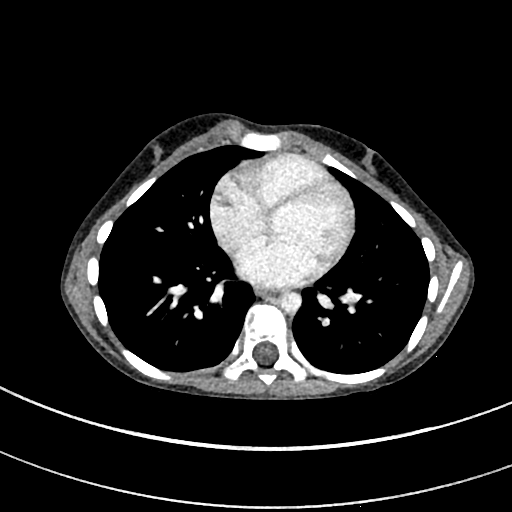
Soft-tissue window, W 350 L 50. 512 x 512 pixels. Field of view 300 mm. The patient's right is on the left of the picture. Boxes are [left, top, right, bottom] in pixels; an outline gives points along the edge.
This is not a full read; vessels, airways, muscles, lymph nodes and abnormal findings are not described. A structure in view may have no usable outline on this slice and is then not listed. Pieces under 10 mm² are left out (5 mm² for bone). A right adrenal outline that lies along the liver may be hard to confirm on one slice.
Axial CT image, girl aged 9, with contrast.
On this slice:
Spinal canal: outline 262,341 268,341 273,343 278,351 277,359 269,365 262,365 258,363 254,359 252,354 254,346. Right lung at outline 221,146 239,146 256,154 242,158 230,167 215,183 209,199 209,224 215,242 231,265 233,277 218,281 208,302 222,303 227,282 243,282 251,289 254,299 245,312 231,350 218,363 187,371 162,369 131,351 114,332 98,285 102,249 116,221 159,178 186,158 with a hole 153,275 159,276 162,282 154,284 151,280 with a hole 178,283 186,285 189,290 177,306 172,310 169,308 171,298 168,296 149,315 148,311 165,295 166,289 with a hole 194,304 204,312 201,320 193,316 191,306. Left lung at outline 333,170 360,182 396,212 421,243 429,271 421,314 404,346 385,363 359,373 337,373 312,364 300,350 292,331 294,319 302,307 303,290 313,287 342,259 356,233 354,202 with a hole 349,287 363,296 353,314 337,299 with a hole 319,291 332,298 336,304 332,310 324,309 317,302 with a hole 324,316 330,319 326,327 318,319. Heart: outline 274,151 303,155 327,169 348,191 355,212 353,234 337,262 316,280 292,289 254,288 250,282 240,279 231,259 219,245 210,220 210,200 219,180 243,161. Esophagus at [258, 290, 282, 298]. The nipple region of the right breast is at [149, 139, 163, 166]. Nipple region of the left breast: outline 367,148 370,148 374,152 372,164 378,176 368,172 359,164 359,159 362,153. Skeleton at [87, 258, 98, 284]; [93, 296, 107, 325]; [97, 221, 112, 242]; outline 125,350 132,353 163,374 168,376 169,378 155,378 141,372 128,361 123,353; outline 152,178 154,178 154,180 149,187 136,200 128,205 127,201 129,197 142,184; outline 264,304 273,306 283,316 287,354 305,371 303,379 296,381 294,375 287,369 278,370 274,367 279,358 279,351 278,347 268,339 259,341 252,348 251,356 257,366 255,369 244,369 235,379 225,375 226,370 243,353 246,336 245,324 250,309 256,305; outline 248,134 275,136 279,140 279,144 275,149 267,150 259,150 248,147 242,143 244,138; [259, 374, 275, 384]; outline 292,342 295,343 295,345 306,362 316,370 322,372 342,375 360,374 377,369 382,369 383,372 377,377 365,382 348,384 334,381 323,374 317,375 313,373 308,367 301,362 293,354 291,350; outline 327,155 331,156 348,169 354,176 344,172 333,165 325,163 323,159; [391, 202, 415, 226]; outline 424,316 427,320 425,329 417,343 410,350 408,350 408,344 412,333 418,322; [422, 238, 435, 260]; [428, 276, 438, 301]; outline 458,262 461,262 461,269 459,275 442,309 438,311 438,307 448,288 453,269. Outer skin contour at outline 208,113 232,114 264,124 314,124 350,136 384,158 443,222 471,260 473,287 448,336 418,368 378,389 338,399 298,403 225,401 149,388 113,366 89,343 68,312 61,292 62,269 75,233 111,184 152,139 182,120.